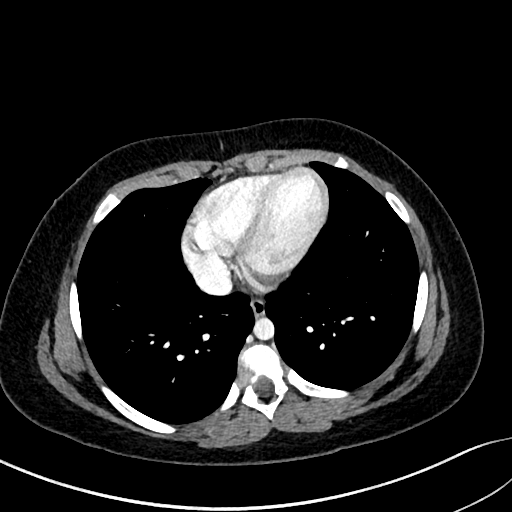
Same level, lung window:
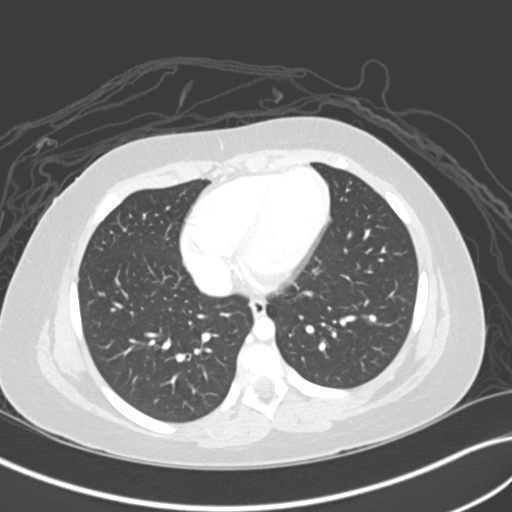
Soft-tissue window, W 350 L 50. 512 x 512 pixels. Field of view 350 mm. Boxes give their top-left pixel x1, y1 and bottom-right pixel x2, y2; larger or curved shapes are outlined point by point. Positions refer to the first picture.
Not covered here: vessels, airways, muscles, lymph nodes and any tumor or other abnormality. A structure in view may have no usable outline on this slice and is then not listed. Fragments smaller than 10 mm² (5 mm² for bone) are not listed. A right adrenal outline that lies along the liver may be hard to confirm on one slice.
Axial CT, female, 10 years old, contrast given.
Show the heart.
Outline [296, 167, 307, 167, 317, 173, 328, 194, 325, 220, 296, 264, 264, 292, 235, 287, 215, 295, 202, 290, 182, 252, 184, 227, 200, 199, 235, 178, 284, 172]; about 64.5 cm² on this slice.
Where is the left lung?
Outline [314, 162, 346, 170, 368, 184, 405, 225, 417, 258, 415, 303, 411, 325, 401, 348, 378, 375, 348, 389, 313, 383, 291, 367, 280, 354, 276, 344, 276, 326, 266, 314, 267, 297, 279, 294, 286, 284, 294, 281, 330, 220, 328, 184, 312, 166] with a hole [347, 315, 356, 318, 343, 326, 339, 321] with a hole [307, 325, 314, 329, 310, 334, 305, 330]; about 100.1 cm² on this slice.
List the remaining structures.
- Spinal canal: x1=254 y1=378 x2=273 y2=396
- Right lung: outline [199, 178, 209, 183, 197, 196, 181, 228, 181, 261, 204, 294, 246, 296, 253, 324, 237, 354, 235, 376, 223, 400, 198, 419, 173, 423, 155, 419, 125, 401, 96, 368, 82, 330, 78, 271, 96, 227, 127, 196, 137, 190, 167, 188] with a hole [205, 331, 217, 335, 202, 342, 201, 335] with a hole [168, 338, 170, 346, 164, 350, 161, 347] with a hole [177, 353, 184, 353, 186, 358, 179, 362, 175, 358]; about 126.7 cm² on this slice
- Esophagus: x1=250 y1=300 x2=264 y2=319
- Skeleton: x1=69 y1=284 x2=80 y2=336; outline [110, 194, 114, 195, 119, 200, 119, 202, 101, 219, 98, 221, 94, 221, 94, 217, 98, 208]; outline [103, 388, 106, 388, 111, 391, 138, 412, 153, 420, 171, 427, 173, 431, 169, 433, 158, 432, 136, 423, 125, 416, 113, 405, 104, 393]; outline [234, 383, 238, 388, 237, 397, 229, 407, 222, 409]; outline [256, 345, 267, 346, 274, 351, 278, 357, 279, 366, 282, 371, 282, 381, 287, 387, 270, 419, 258, 409, 249, 406, 242, 401, 245, 389, 248, 386, 251, 386, 256, 396, 256, 400, 260, 404, 268, 405, 279, 397, 275, 391, 275, 386, 271, 378, 264, 374, 260, 374, 253, 382, 251, 380, 256, 373, 245, 364, 242, 356, 246, 350]; outline [290, 370, 294, 371, 301, 378, 316, 386, 339, 390, 344, 392, 345, 395, 341, 397, 326, 398, 306, 394, 290, 382, 288, 378]; x1=335 y1=158 x2=346 y2=167; outline [387, 192, 393, 194, 402, 203, 409, 217, 408, 221, 405, 221, 389, 203, 386, 198]; x1=414 y1=273 x2=427 y2=330
- Outer skin contour: outline [284, 118, 332, 120, 368, 134, 396, 154, 424, 181, 451, 218, 469, 256, 483, 314, 481, 358, 471, 383, 460, 398, 434, 419, 392, 439, 303, 461, 256, 467, 183, 467, 127, 459, 54, 433, 23, 415, 0, 387, 1, 303, 34, 231, 53, 202, 96, 161, 132, 142, 158, 136, 229, 130]